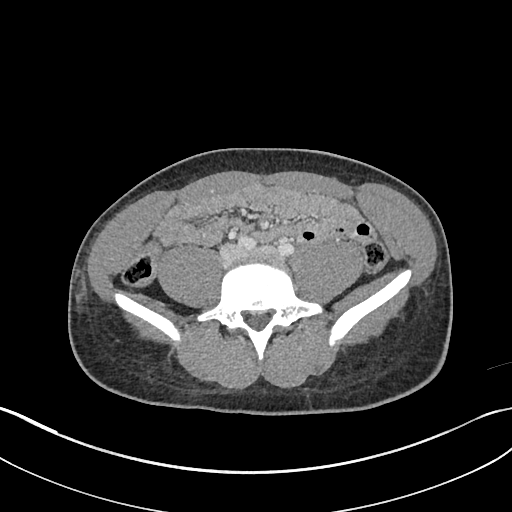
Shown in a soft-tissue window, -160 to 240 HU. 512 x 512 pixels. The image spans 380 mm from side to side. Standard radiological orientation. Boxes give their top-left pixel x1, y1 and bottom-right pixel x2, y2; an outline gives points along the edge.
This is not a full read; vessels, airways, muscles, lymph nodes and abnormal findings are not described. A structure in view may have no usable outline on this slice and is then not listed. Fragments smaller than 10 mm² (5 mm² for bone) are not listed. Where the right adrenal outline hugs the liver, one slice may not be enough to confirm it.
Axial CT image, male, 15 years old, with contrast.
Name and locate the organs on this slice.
[{"structure": "large intestine", "location": ["outline [153, 238, 158, 240, 161, 246, 161, 253, 155, 264, 155, 274, 153, 280, 147, 286, 141, 288, 131, 287, 125, 284, 121, 279, 122, 271, 142, 246, 147, 241]", "outline [370, 241, 382, 242, 389, 256, 386, 265, 381, 270, 371, 275, 369, 275, 366, 272, 364, 254, 362, 250, 362, 245]"], "area": "11.0 cm²"},
{"structure": "small intestine", "location": ["outline [255, 182, 343, 200, 363, 214, 377, 232, 377, 239, 360, 242, 336, 238, 304, 244, 293, 237, 281, 236, 263, 243, 229, 225, 222, 240, 212, 247, 186, 242, 165, 249, 161, 241, 152, 235, 173, 205, 207, 202]"], "area": "51.8 cm²"},
{"structure": "bones", "location": ["outline [116, 294, 121, 294, 168, 320, 179, 334, 179, 339, 173, 339, 148, 321, 121, 307, 116, 301]", "outline [249, 264, 263, 264, 284, 272, 289, 277, 298, 299, 316, 303, 321, 308, 321, 311, 299, 317, 287, 326, 273, 326, 261, 359, 245, 328, 230, 328, 214, 317, 198, 319, 219, 304, 224, 276, 235, 268] with a hole [268, 308, 274, 308, 276, 312, 259, 332, 245, 324, 240, 315, 242, 310]", "outline [407, 270, 409, 270, 410, 276, 404, 286, 382, 304, 360, 318, 342, 337, 336, 339, 333, 344, 330, 344, 329, 342, 332, 328, 337, 320, 346, 311, 378, 292, 401, 273]"]},
{"structure": "skin surface", "location": ["outline [225, 148, 299, 148, 337, 154, 392, 175, 429, 204, 441, 224, 447, 243, 453, 309, 445, 359, 428, 383, 403, 397, 367, 409, 261, 415, 145, 403, 109, 391, 85, 373, 70, 343, 68, 296, 74, 262, 88, 230, 106, 209, 152, 174, 190, 156]"]}]